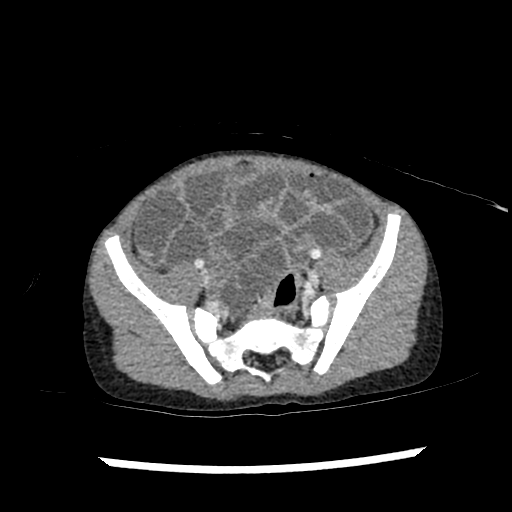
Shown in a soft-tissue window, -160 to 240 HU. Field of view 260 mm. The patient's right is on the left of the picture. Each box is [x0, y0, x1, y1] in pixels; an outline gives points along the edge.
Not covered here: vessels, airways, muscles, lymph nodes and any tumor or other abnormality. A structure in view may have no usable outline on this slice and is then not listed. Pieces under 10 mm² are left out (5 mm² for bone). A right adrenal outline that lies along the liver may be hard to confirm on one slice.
Axial CT, 5-year-old female, contrast-enhanced.
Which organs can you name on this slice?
Small bowel and large bowel.
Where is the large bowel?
At [262, 271, 299, 314]; area 2.8 cm².
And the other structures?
Small bowel: outline 244,166 294,170 334,180 352,190 369,206 375,223 364,245 349,255 333,256 313,246 304,270 285,270 270,291 241,317 230,321 230,308 215,296 208,266 202,257 182,259 169,268 154,267 138,255 133,231 143,205 162,188 203,172; area 57.5 cm²
Bone: outline 116,235 128,263 143,284 162,301 172,305 185,306 192,335 201,346 210,365 221,377 219,381 211,384 200,375 188,362 158,317 122,283 105,246 107,239; outline 321,296 325,296 329,304 327,319 318,326 322,337 307,363 302,364 294,360 292,352 286,346 269,352 247,348 241,353 242,363 248,368 266,374 269,377 267,380 244,367 232,371 226,369 210,353 209,344 198,337 194,327 195,310 200,308 217,318 215,334 219,340 232,336 247,323 260,319 275,319 305,331 314,327 310,309; outline 389,214 397,214 400,217 391,263 368,296 328,368 320,374 314,368 323,351 325,337 337,303 335,295 356,285 369,269 383,241
Body surface (skin): outline 235,149 284,152 324,164 398,204 411,216 431,250 441,294 441,348 437,363 427,378 404,389 327,404 277,405 216,412 124,401 109,395 98,385 84,349 82,310 86,268 97,237 133,196 166,171 201,154